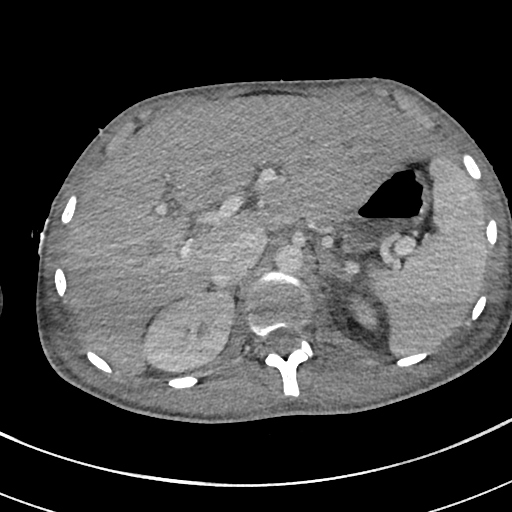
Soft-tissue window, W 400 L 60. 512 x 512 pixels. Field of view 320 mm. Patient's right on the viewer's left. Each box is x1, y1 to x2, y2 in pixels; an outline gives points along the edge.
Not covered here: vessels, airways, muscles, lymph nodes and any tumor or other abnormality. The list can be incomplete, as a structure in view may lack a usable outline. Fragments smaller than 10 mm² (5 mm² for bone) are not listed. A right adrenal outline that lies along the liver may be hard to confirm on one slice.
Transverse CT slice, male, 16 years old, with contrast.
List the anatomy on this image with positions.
[{"structure": "liver", "location": ["outline [260, 96, 379, 102, 437, 133, 456, 148, 449, 155, 438, 154, 391, 165, 336, 222, 309, 219, 273, 229, 267, 234, 264, 247, 252, 267, 233, 286, 197, 290, 162, 305, 154, 312, 141, 335, 141, 354, 145, 362, 142, 372, 129, 373, 116, 367, 99, 356, 84, 339, 68, 291, 68, 239, 88, 184, 114, 154, 152, 119, 193, 105]"]},
{"structure": "right kidney", "location": ["outline [199, 292, 224, 293, 233, 301, 231, 327, 222, 350, 208, 363, 190, 370, 165, 371, 152, 367, 145, 360, 143, 347, 153, 321, 165, 306]"]},
{"structure": "spinal canal", "location": ["x1=271 y1=328 x2=295 y2=352"]},
{"structure": "left adrenal gland", "location": ["outline [313, 235, 346, 269, 350, 277, 348, 281, 335, 275, 321, 274, 319, 272, 319, 260, 312, 244]"]},
{"structure": "stomach", "location": ["outline [398, 164, 410, 165, 427, 178, 431, 192, 431, 208, 426, 218, 415, 228, 398, 231, 375, 242, 360, 243, 346, 239, 340, 233, 342, 220, 364, 199, 376, 182]"]},
{"structure": "left kidney", "location": ["outline [352, 292, 356, 292, 359, 294, 375, 311, 377, 316, 377, 324, 374, 330, 362, 325, 349, 310, 346, 304, 346, 297]"]},
{"structure": "spleen", "location": ["outline [438, 157, 455, 163, 479, 192, 486, 251, 483, 277, 477, 296, 456, 330, 434, 347, 398, 355, 389, 348, 391, 331, 386, 306, 369, 289, 367, 271, 371, 267, 401, 271, 424, 236, 438, 231, 434, 223, 434, 181, 430, 174, 430, 165]"]},
{"structure": "skeleton", "location": ["x1=55 y1=269 x2=66 y2=295", "x1=62 y1=196 x2=75 y2=222", "x1=87 y1=352 x2=111 y2=372", "x1=169 y1=377 x2=196 y2=388", "x1=253 y1=323 x2=284 y2=335", "outline [271, 272, 281, 272, 291, 276, 297, 280, 297, 284, 287, 282, 285, 280, 262, 279, 265, 275]", "outline [303, 341, 305, 341, 308, 344, 311, 350, 311, 355, 309, 355, 307, 359, 300, 362, 296, 366, 296, 381, 299, 393, 296, 396, 287, 395, 284, 392, 283, 380, 280, 371, 275, 366, 268, 365, 265, 360, 269, 354, 273, 353, 279, 356, 284, 361, 286, 361, 295, 350, 301, 348, 301, 343]", "x1=398 y1=353 x2=425 y2=366", "x1=464 y1=156 x2=480 y2=178", "x1=472 y1=296 x2=485 y2=319", "x1=486 y1=220 x2=496 y2=244"]},
{"structure": "outer skin contour", "location": ["outline [373, 77, 406, 84, 440, 106, 479, 147, 510, 200, 511, 326, 510, 332, 491, 355, 445, 385, 379, 409, 338, 415, 289, 415, 239, 423, 186, 423, 135, 414, 79, 389, 57, 373, 42, 348, 36, 320, 38, 239, 64, 178, 106, 125, 146, 98, 195, 86, 257, 80]"]}]